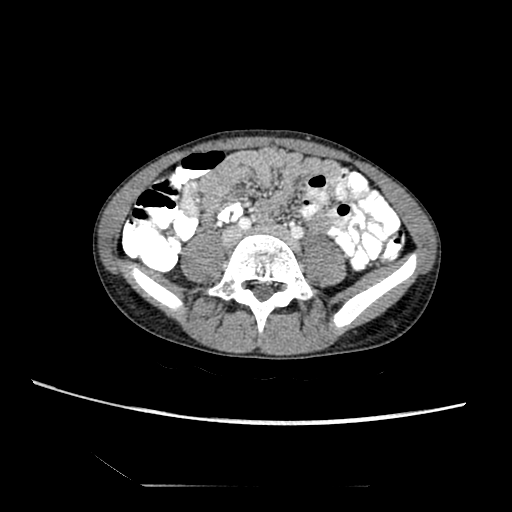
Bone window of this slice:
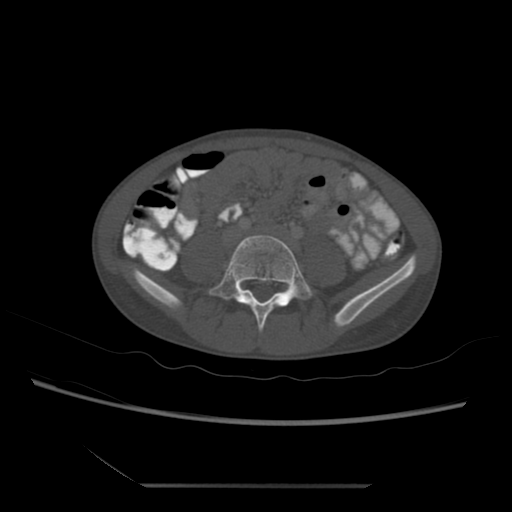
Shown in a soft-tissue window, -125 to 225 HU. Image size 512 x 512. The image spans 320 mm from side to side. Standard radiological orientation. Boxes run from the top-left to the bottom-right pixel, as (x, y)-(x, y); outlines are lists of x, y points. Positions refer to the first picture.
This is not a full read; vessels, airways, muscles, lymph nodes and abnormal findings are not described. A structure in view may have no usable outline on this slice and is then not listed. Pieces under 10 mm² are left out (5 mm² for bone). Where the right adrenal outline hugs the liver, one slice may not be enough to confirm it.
Axial CT image, 10-year-old male.
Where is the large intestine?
Outline (215, 149) (226, 150) (228, 155) (181, 188) (179, 205) (182, 211) (198, 219) (199, 223) (181, 248) (176, 265) (161, 273) (125, 253) (122, 232) (136, 198) (151, 184) (173, 172) (182, 156) (197, 150); outline (401, 227) (403, 228) (405, 236) (403, 250) (391, 261) (383, 262) (380, 259) (381, 252) (386, 246) (391, 236).
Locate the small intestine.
Outline (268, 145) (333, 159) (366, 177) (400, 222) (384, 239) (374, 259) (356, 270) (334, 240) (306, 228) (298, 215) (306, 186) (304, 175) (293, 183) (289, 201) (270, 211) (259, 210) (256, 202) (280, 186) (284, 178) (280, 169) (272, 171) (268, 188) (236, 185) (228, 199) (241, 203) (245, 213) (232, 223) (216, 220) (204, 225) (200, 217) (184, 210) (182, 192) (188, 182) (213, 172) (234, 152).
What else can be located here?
Skeleton: outline (134, 268) (138, 269) (156, 283) (171, 292) (177, 297) (181, 304) (175, 308) (172, 308) (150, 295) (136, 281) (136, 279) (133, 276); outline (260, 234) (277, 238) (289, 249) (312, 294) (304, 299) (293, 297) (285, 306) (275, 306) (267, 315) (261, 331) (249, 305) (240, 303) (233, 297) (225, 299) (209, 293) (209, 290) (222, 280) (237, 245) (248, 236) with a hole (246, 279) (280, 281) (285, 285) (285, 289) (261, 302) (250, 290) (242, 287) (241, 284); outline (412, 255) (415, 255) (415, 267) (413, 272) (407, 278) (374, 300) (348, 324) (343, 326) (336, 325) (334, 316) (346, 302) (383, 279) (391, 277) (399, 272)
Outer skin contour: outline (250, 128) (306, 132) (337, 142) (390, 174) (428, 212) (440, 240) (437, 280) (425, 309) (400, 336) (370, 349) (304, 359) (230, 357) (157, 337) (130, 320) (112, 301) (100, 280) (92, 251) (94, 225) (107, 198) (135, 170) (168, 150) (216, 132)